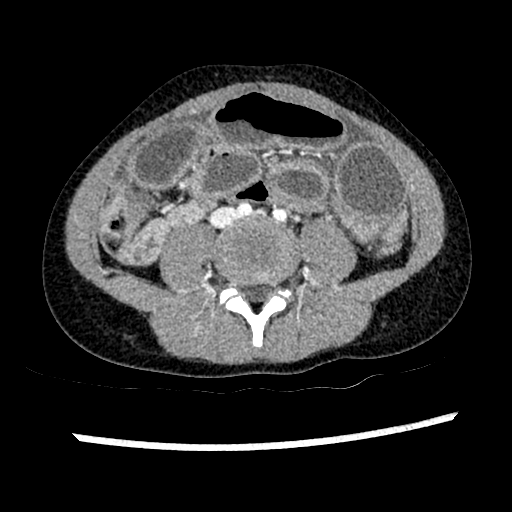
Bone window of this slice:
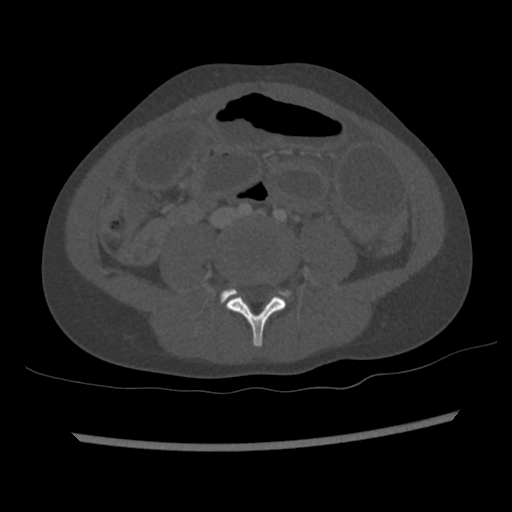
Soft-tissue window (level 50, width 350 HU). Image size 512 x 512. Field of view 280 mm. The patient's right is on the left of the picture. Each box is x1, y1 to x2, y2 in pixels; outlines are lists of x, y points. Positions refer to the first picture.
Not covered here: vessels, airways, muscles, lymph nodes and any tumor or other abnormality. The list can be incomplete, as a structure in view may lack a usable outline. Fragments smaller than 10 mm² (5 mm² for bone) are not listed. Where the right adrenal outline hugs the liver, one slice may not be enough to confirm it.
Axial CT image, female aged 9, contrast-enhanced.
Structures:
- Large intestine: outline [117, 177, 124, 177, 145, 190, 153, 198, 155, 207, 137, 228, 122, 252, 117, 257, 113, 257, 102, 247, 98, 239, 97, 225, 107, 187, 110, 181]; outline [260, 178, 268, 181, 283, 198, 300, 203, 315, 203, 333, 192, 352, 214, 365, 220, 385, 220, 397, 214, 406, 205, 410, 214, 403, 248, 396, 255, 376, 259, 373, 247, 351, 239, 339, 221, 328, 211, 302, 214, 277, 203, 253, 204, 241, 201, 228, 204, 226, 202, 237, 189]
- Small intestine: outline [248, 90, 263, 90, 339, 116, 347, 129, 345, 143, 374, 140, 386, 146, 405, 176, 405, 201, 387, 217, 372, 219, 355, 214, 334, 190, 320, 200, 301, 201, 283, 195, 266, 177, 259, 176, 219, 200, 201, 220, 173, 229, 153, 264, 135, 266, 120, 263, 119, 258, 148, 221, 187, 201, 190, 196, 177, 187, 149, 190, 133, 180, 125, 169, 137, 143, 167, 122, 209, 112, 223, 101]
- Bones: outline [230, 288, 234, 288, 236, 290, 236, 295, 241, 297, 248, 305, 251, 312, 255, 315, 260, 313, 265, 305, 275, 295, 285, 301, 285, 307, 271, 314, 266, 320, 262, 332, 262, 344, 260, 346, 255, 346, 253, 344, 253, 334, 251, 326, 245, 317, 238, 312, 228, 309, 225, 306, 225, 302, 220, 302, 220, 294, 222, 291]
- Skin surface: outline [290, 63, 326, 68, 362, 86, 421, 141, 450, 178, 465, 213, 471, 246, 469, 284, 452, 319, 433, 337, 407, 351, 380, 358, 343, 359, 286, 375, 215, 378, 170, 375, 118, 365, 76, 344, 55, 320, 46, 300, 42, 277, 44, 241, 50, 215, 74, 170, 138, 104, 182, 72, 212, 64, 263, 66]